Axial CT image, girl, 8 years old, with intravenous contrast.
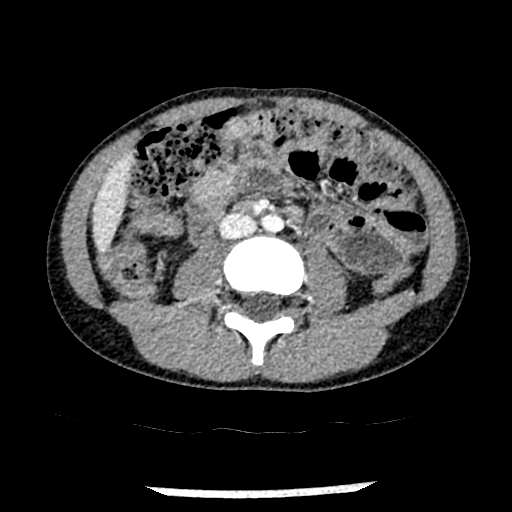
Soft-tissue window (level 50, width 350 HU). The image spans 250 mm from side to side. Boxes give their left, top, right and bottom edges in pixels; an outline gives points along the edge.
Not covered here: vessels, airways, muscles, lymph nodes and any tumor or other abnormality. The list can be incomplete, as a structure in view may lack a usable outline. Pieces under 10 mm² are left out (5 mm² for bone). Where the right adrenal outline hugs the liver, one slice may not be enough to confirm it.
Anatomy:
Liver at outline (134, 148) (135, 151) (127, 179) (125, 206) (109, 247) (103, 253) (99, 253) (95, 247) (92, 234) (92, 215) (98, 189) (109, 168) (127, 151). The small bowel is at outline (241, 114) (244, 114) (243, 122) (248, 132) (259, 132) (266, 138) (282, 134) (299, 144) (349, 155) (357, 161) (361, 177) (382, 180) (398, 187) (415, 202) (428, 225) (428, 242) (421, 262) (402, 263) (385, 274) (357, 274) (323, 243) (304, 234) (303, 225) (313, 204) (333, 202) (353, 208) (358, 203) (358, 198) (346, 183) (329, 178) (314, 182) (299, 178) (291, 194) (285, 196) (270, 196) (263, 191) (244, 193) (225, 208) (213, 237) (201, 245) (192, 244) (187, 233) (184, 202) (205, 175) (236, 159) (237, 147) (227, 136) (227, 131) (231, 120). Large bowel: outline (129, 231) (135, 233) (144, 242) (152, 276) (156, 284) (154, 295) (146, 299) (134, 299) (115, 293) (105, 283) (98, 268) (103, 256); outline (232, 107) (237, 109) (237, 113) (228, 121) (225, 137) (234, 145) (235, 157) (203, 174) (188, 194) (174, 196) (168, 202) (169, 210) (184, 225) (183, 234) (176, 239) (166, 239) (135, 227) (128, 218) (131, 211) (128, 202) (129, 178) (138, 141) (164, 126); outline (268, 106) (298, 108) (370, 135) (406, 167) (417, 185) (417, 197) (411, 197) (392, 181) (362, 175) (360, 161) (348, 153) (296, 141) (281, 131) (267, 136) (259, 130) (248, 130) (246, 117) (253, 111); outline (402, 266) (413, 266) (415, 269) (409, 277) (394, 285) (385, 292) (378, 292) (373, 289) (372, 280) (374, 278) (391, 274). Right kidney at left=169, top=251, right=180, bottom=261. The bone is at outline (268, 237) (289, 244) (298, 253) (305, 277) (300, 286) (289, 294) (266, 290) (243, 291) (232, 287) (224, 272) (224, 262) (232, 249) (244, 240); outline (228, 312) (238, 313) (242, 317) (255, 323) (262, 324) (265, 322) (277, 320) (282, 316) (290, 317) (293, 320) (294, 327) (290, 332) (276, 333) (266, 341) (263, 347) (263, 361) (260, 365) (257, 365) (251, 360) (252, 345) (250, 341) (239, 330) (226, 325) (224, 317). The body surface (skin) is at outline (220, 87) (312, 88) (343, 96) (391, 123) (434, 164) (449, 186) (465, 223) (469, 242) (469, 274) (455, 317) (440, 339) (424, 354) (395, 371) (337, 389) (313, 392) (216, 390) (170, 383) (128, 370) (92, 351) (71, 332) (52, 298) (46, 253) (52, 217) (72, 174) (103, 139) (133, 118) (182, 94).